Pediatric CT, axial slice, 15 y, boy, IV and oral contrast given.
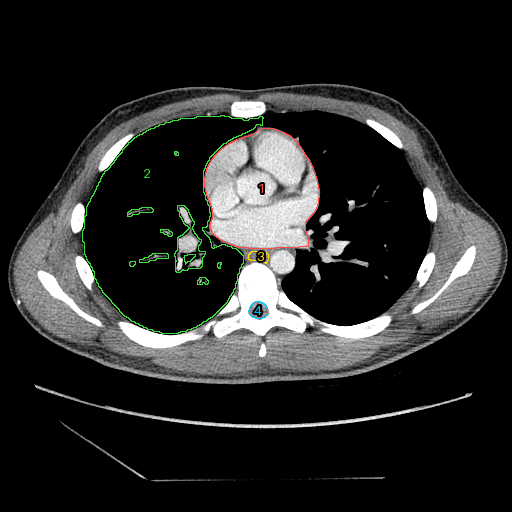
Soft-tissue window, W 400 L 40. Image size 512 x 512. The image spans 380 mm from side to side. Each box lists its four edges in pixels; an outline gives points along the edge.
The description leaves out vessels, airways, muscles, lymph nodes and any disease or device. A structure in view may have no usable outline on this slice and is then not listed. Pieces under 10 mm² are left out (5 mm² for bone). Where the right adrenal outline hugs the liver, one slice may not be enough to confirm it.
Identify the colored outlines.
1: heart
2: right lung
3: esophagus
4: spinal canal
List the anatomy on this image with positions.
- Spinal canal: outline (255, 301) (260, 301) (266, 305) (267, 314) (265, 317) (255, 318) (249, 314) (249, 307)
- Right lung: outline (220, 115) (244, 120) (263, 117) (262, 125) (257, 124) (224, 143) (209, 158) (203, 171) (203, 191) (210, 216) (207, 226) (202, 229) (213, 248) (221, 244) (236, 248) (243, 255) (243, 263) (233, 292) (212, 317) (178, 333) (153, 331) (124, 316) (98, 286) (82, 241) (86, 206) (104, 171) (134, 137) (172, 120) with a hole (178, 205) (188, 210) (194, 222) (192, 229) (201, 240) (198, 250) (205, 252) (199, 268) (179, 272) (175, 270) (174, 255) (177, 238) (189, 227) (179, 215) with a hole (142, 207) (153, 210) (127, 215) (132, 209) with a hole (153, 253) (166, 253) (168, 257) (139, 261) with a hole (200, 277) (204, 277) (208, 282) (198, 284) (197, 281); left=183, top=254, right=195, bottom=264; about 129.4 cm² on this slice
- Left lung: outline (313, 111) (359, 122) (392, 144) (403, 156) (421, 190) (423, 209) (429, 223) (427, 248) (409, 286) (378, 315) (350, 325) (318, 319) (295, 303) (282, 287) (282, 281) (296, 266) (296, 257) (313, 249) (324, 264) (346, 262) (365, 268) (370, 265) (357, 257) (341, 257) (351, 240) (336, 237) (340, 229) (336, 224) (325, 231) (324, 247) (314, 245) (314, 231) (307, 224) (320, 205) (321, 190) (312, 160) (298, 135) (264, 123) (264, 116) (269, 113) with a hole (378, 184) (374, 201) (351, 212) (347, 210) (346, 197) (353, 198) (358, 204) (363, 203) with a hole (327, 211) (332, 213) (332, 218) (320, 227) (317, 218) with a hole (316, 262) (322, 279) (310, 292) (315, 279) (309, 266); about 112.5 cm² on this slice
- Heart: outline (261, 128) (273, 128) (290, 135) (313, 167) (319, 197) (315, 211) (305, 222) (306, 246) (238, 247) (222, 241) (210, 229) (212, 209) (204, 187) (209, 162) (228, 143); about 61.5 cm² on this slice
- Esophagus: outline (251, 251) (266, 252) (268, 254) (267, 262) (265, 263) (259, 260) (248, 259) (248, 254); about 1.2 cm² on this slice
- Skeleton: outline (40, 270) (53, 276) (62, 291) (84, 313) (98, 320) (100, 324) (97, 325) (88, 321) (79, 315) (64, 301) (54, 297) (44, 287) (39, 279) (38, 272); outline (78, 204) (80, 204) (83, 207) (83, 223) (80, 229) (75, 232) (71, 227) (71, 215) (74, 208); outline (78, 256) (86, 262) (91, 270) (93, 279) (89, 287) (85, 285) (78, 273) (75, 263) (75, 260); outline (128, 135) (130, 135) (131, 137) (123, 145) (112, 161) (105, 168) (100, 169) (100, 162) (107, 151) (122, 138); outline (121, 322) (126, 322) (150, 332) (162, 335) (194, 335) (197, 337) (194, 339) (186, 340) (171, 347) (152, 348) (144, 346) (127, 336) (120, 326); outline (253, 263) (262, 264) (268, 268) (275, 279) (276, 289) (311, 320) (311, 323) (308, 321) (305, 323) (302, 332) (275, 325) (262, 335) (242, 327) (219, 338) (214, 333) (214, 326) (218, 322) (233, 317) (241, 310) (241, 306) (238, 305) (231, 311) (222, 311) (233, 296) (238, 296) (240, 275) (246, 266) with a hole (257, 300) (263, 302) (269, 310) (269, 313) (261, 319) (256, 319) (248, 314) (250, 305) with a hole (277, 302) (283, 307) (299, 311) (301, 317) (280, 312) (275, 306); outline (246, 101) (262, 102) (264, 110) (258, 115) (248, 117) (233, 115) (233, 103); left=259, top=344, right=266, bottom=356; outline (383, 316) (387, 316) (389, 318) (388, 324) (382, 330) (371, 336) (363, 338) (343, 338) (327, 331) (324, 331) (325, 328) (329, 327) (327, 324) (335, 326) (353, 326); outline (368, 120) (377, 122) (393, 132) (401, 142) (401, 146) (395, 145) (384, 137) (368, 124); outline (471, 246) (475, 248) (475, 255) (474, 260) (468, 271) (463, 275) (460, 275) (452, 280) (433, 301) (418, 312) (414, 313) (413, 309) (418, 304) (427, 301) (435, 295) (444, 285) (456, 264) (466, 250); outline (430, 253) (433, 254) (435, 259) (434, 266) (426, 281) (422, 285) (420, 285) (420, 281) (417, 277) (418, 270) (424, 258); outline (427, 188) (433, 194) (436, 201) (437, 214) (434, 220) (431, 220) (426, 213) (423, 194) (424, 190)
- Outer skin contour: outline (298, 84) (341, 84) (383, 94) (401, 104) (432, 135) (459, 183) (497, 224) (508, 249) (507, 265) (499, 284) (472, 317) (440, 339) (365, 373) (334, 379) (245, 384) (169, 381) (108, 367) (62, 349) (24, 318) (14, 302) (8, 282) (14, 248) (79, 145) (109, 112) (132, 100) (175, 88) (213, 86) (256, 90)